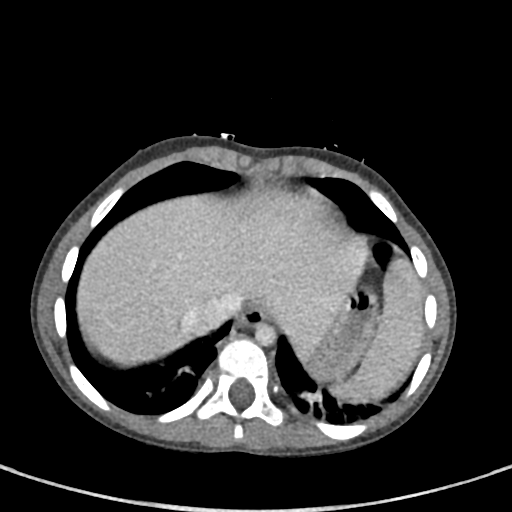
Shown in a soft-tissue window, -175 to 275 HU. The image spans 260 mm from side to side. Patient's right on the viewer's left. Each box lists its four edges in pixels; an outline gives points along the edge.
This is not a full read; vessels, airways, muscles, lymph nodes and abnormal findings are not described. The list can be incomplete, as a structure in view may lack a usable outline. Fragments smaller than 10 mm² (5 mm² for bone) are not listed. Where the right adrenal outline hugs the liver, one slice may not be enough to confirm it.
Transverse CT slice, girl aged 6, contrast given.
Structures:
Right lung at outline (181, 162) (232, 172) (236, 179) (226, 187) (158, 199) (118, 219) (100, 235) (83, 258) (75, 285) (73, 311) (81, 343) (98, 366) (117, 374) (149, 370) (153, 366) (168, 368) (174, 357) (196, 343) (202, 346) (224, 327) (227, 328) (226, 333) (212, 344) (215, 356) (199, 374) (191, 362) (184, 363) (173, 369) (171, 378) (159, 389) (162, 394) (179, 378) (183, 379) (185, 375) (194, 378) (195, 386) (181, 404) (160, 413) (136, 413) (107, 399) (76, 364) (68, 344) (66, 293) (81, 248) (117, 202) (139, 182); about 23.5 cm² on this slice. Liver at outline (200, 195) (221, 198) (228, 214) (253, 226) (287, 230) (336, 222) (365, 238) (367, 249) (361, 273) (306, 363) (301, 362) (287, 333) (263, 301) (258, 297) (242, 298) (236, 291) (207, 299) (189, 309) (180, 319) (179, 328) (190, 339) (182, 346) (140, 365) (117, 367) (106, 364) (97, 359) (86, 345) (78, 324) (76, 304) (82, 271) (94, 248) (113, 228) (138, 212) (163, 202); about 81.2 cm² on this slice. The heart is at outline (285, 184) (310, 188) (329, 201) (336, 209) (336, 213) (328, 219) (308, 225) (271, 227) (248, 222) (232, 214) (226, 208) (228, 199) (236, 194); about 9.4 cm² on this slice. Spinal canal: left=229, top=379, right=253, bottom=408. Esophagus at left=239, top=309, right=265, bottom=326; about 1.0 cm² on this slice. Left lung at outline (282, 338) (284, 338) (288, 344) (301, 369) (313, 383) (313, 386) (311, 388) (303, 387) (301, 389) (288, 391) (282, 384) (282, 380) (280, 378) (278, 368) (276, 365) (276, 355) (278, 353) (278, 346); outline (325, 178) (337, 178) (354, 184) (395, 227) (402, 239) (403, 245) (382, 235) (370, 231) (362, 231) (353, 227) (346, 211) (318, 187) (318, 182); about 8.4 cm² on this slice. Stomach at outline (360, 286) (369, 288) (377, 300) (375, 325) (367, 347) (356, 365) (346, 375) (333, 381) (317, 381) (310, 373) (310, 362) (348, 298); about 9.6 cm² on this slice. The spleen is at outline (400, 258) (411, 266) (421, 290) (423, 323) (416, 357) (403, 379) (385, 395) (363, 402) (342, 399) (330, 387) (351, 377) (360, 366) (382, 316) (386, 272); about 16.2 cm² on this slice. Large intestine: left=370, top=240, right=395, bottom=273; about 1.6 cm² on this slice. The skeleton is at left=54, top=299, right=65, bottom=334; left=62, top=248, right=77, bottom=280; outline (72, 367) (76, 368) (101, 396) (107, 405) (105, 409) (94, 403) (77, 386) (72, 378) (70, 371); outline (117, 190) (121, 192) (117, 200) (105, 215) (97, 223) (93, 224) (92, 217) (96, 209) (109, 195); outline (239, 340) (251, 342) (263, 353) (267, 367) (267, 395) (281, 413) (280, 422) (273, 425) (260, 417) (245, 417) (242, 414) (253, 403) (256, 396) (251, 383) (242, 376) (237, 377) (230, 384) (227, 393) (235, 410) (234, 414) (220, 411) (201, 418) (196, 409) (178, 419) (163, 421) (161, 418) (165, 414) (190, 400) (207, 380) (211, 382) (211, 390) (199, 406) (201, 407) (216, 392) (220, 377) (225, 372) (220, 365) (220, 355) (229, 344); left=234, top=427, right=241, bottom=437; left=319, top=423, right=363, bottom=439; left=371, top=192, right=395, bottom=219; left=410, top=355, right=429, bottom=392; left=412, top=248, right=427, bottom=275; left=425, top=296, right=435, bottom=325. Outer skin contour: outline (194, 135) (225, 136) (260, 147) (322, 148) (353, 158) (375, 171) (395, 190) (431, 237) (453, 285) (453, 342) (443, 371) (428, 397) (388, 435) (355, 449) (302, 457) (175, 451) (135, 441) (104, 425) (81, 409) (55, 380) (36, 344) (30, 312) (34, 280) (48, 244) (80, 201) (135, 153) (163, 140).